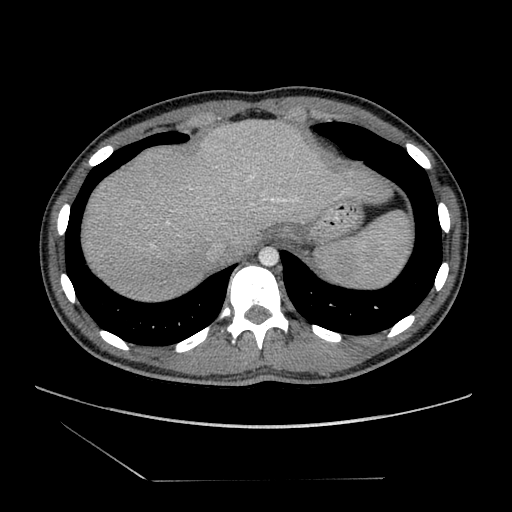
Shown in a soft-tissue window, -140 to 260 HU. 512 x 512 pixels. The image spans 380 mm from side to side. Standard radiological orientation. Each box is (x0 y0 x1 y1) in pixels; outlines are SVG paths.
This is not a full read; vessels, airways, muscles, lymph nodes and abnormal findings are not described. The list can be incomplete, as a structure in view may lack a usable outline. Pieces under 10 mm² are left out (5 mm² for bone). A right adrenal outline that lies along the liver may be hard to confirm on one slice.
Pediatric CT, axial slice, male, 15 years old, IV and oral contrast given.
Anatomy:
| Structure | Location |
|---|---|
| Right lung | outline M164 132L184 134L186 139L143 148L101 178L89 192L79 221L83 264L111 291L141 304H161L181 298L211 276L227 268L231 272L221 307L209 324L179 341L146 345L127 341L101 327L81 303L66 268V230L72 205L91 170L117 150Z |
| Liver | outline M249 119H272L287 124L330 169L341 173L353 169L370 172L391 188L392 196L379 204L356 199L338 201L306 223L269 225L244 256L211 271L194 287L168 300L148 302L133 299L102 281L89 266L81 242L84 210L98 184L146 150L166 146L179 152H192L214 128Z |
| Spinal canal | (247 306 267 323) |
| Stomach | outline M343 202H356L363 208L364 218L355 232L337 239L312 245L292 243L279 237L280 231L287 228H292L304 233L306 232L321 214L332 206Z |
| Left lung | outline M327 122L352 124L399 146L423 169L437 207L441 262L429 290L404 317L372 333H343L313 323L295 307L284 283L282 251L297 258L322 282L361 292H374L390 285L402 273L414 251L416 220L408 194L389 177L362 159L347 155L334 141L315 130L317 125Z |
| Spleen | outline M398 210L404 212L409 220L411 247L403 266L393 279L377 288L362 289L327 281L320 274L312 256L318 247L344 240L372 221Z |
| Bones | (57 204 69 234); outline M63 274L68 278L73 288L74 300L72 302L68 299L62 288L61 277Z; outline M106 146L111 147V153L99 163L91 165L89 162L91 157L98 150Z; outline M102 331H106L118 337L127 346V349L125 350L118 348L108 343L101 336L100 332Z; outline M205 328H207V333L203 341L186 351L179 352L177 350L176 347L180 342Z; (223 308 230 315); outline M248 266L264 268L272 274L280 297L279 310L288 323L285 330L279 327L267 329L261 347H258L251 330L245 329L235 337L228 330L234 316L229 287L234 276L241 269Z with a hole M255 302L272 313L269 318L260 324L252 323L243 316L244 312Z; outline M315 325L338 334L340 337L339 340L336 342H330L316 335L313 331V326Z; outline M410 315L414 318L411 324L398 334L389 337L388 334L391 331V329L400 320Z; outline M407 144L415 146L425 155L430 164L429 167H423L409 154L406 145Z; (435 263 448 290); (438 203 450 231) |
| Skin surface | outline M287 86L336 90L374 102L408 124L441 157L461 191L468 222L463 277L443 319L427 337L403 355L362 375L331 383L298 385L268 381L233 388L182 385L132 375L95 358L73 339L60 322L46 293L40 267L42 219L66 171L103 131L125 116L152 104L208 90L255 92Z |